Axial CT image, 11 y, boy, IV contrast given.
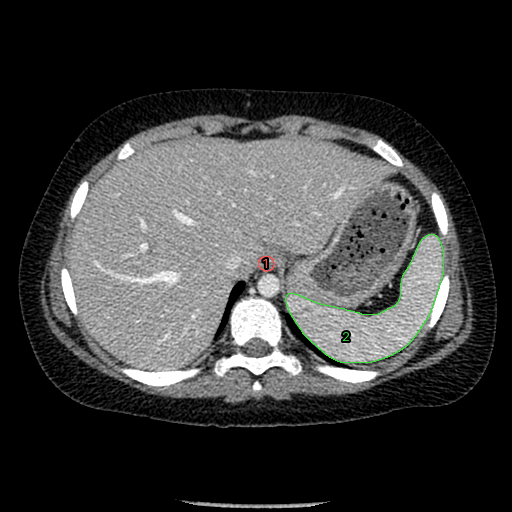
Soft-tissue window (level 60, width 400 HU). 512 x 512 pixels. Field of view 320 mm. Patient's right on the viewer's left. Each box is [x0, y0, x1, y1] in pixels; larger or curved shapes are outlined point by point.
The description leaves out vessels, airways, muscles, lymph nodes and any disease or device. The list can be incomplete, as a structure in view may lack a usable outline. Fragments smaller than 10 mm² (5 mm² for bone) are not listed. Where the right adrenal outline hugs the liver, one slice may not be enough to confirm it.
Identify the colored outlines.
1: esophagus
2: spleen
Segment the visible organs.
- Liver: outline 292,136 335,144 384,162 397,172 368,186 345,210 319,250 310,253 267,250 260,253 249,274 232,286 209,342 186,364 172,369 150,369 131,365 105,351 82,322 68,265 69,242 75,220 99,180 124,160 165,142 200,138 261,140
- Right lung: [230, 283, 242, 300]
- Spinal canal: outline 252,340 260,340 265,344 266,351 264,354 259,356 253,356 248,353 247,344
- Esophagus: [258, 256, 274, 271]
- Spleen: outline 428,234 436,235 442,246 442,278 428,317 405,347 371,362 340,362 326,355 302,333 286,305 288,293 362,314 377,314 398,301 402,275 419,242
- Stomach: outline 383,181 403,187 411,196 416,210 411,241 391,278 373,295 354,304 322,301 289,289 286,274 290,263 316,256 324,250 352,205 368,189
- Bones: outline 63,270 66,270 69,275 75,299 75,312 70,308 64,296 61,282 61,275; outline 83,183 87,184 87,193 79,210 74,216 72,216 70,209 72,201 75,193; [118, 144, 133, 158]; outline 127,370 139,370 145,372 186,372 190,370 196,371 193,375 181,379 175,383 171,383 169,385 156,386 149,385 134,379 126,373; outline 274,352 279,352 284,356 292,356 297,359 301,364 300,370 295,374 291,374 284,367 280,365 273,365 268,367 261,373 257,374 246,367 236,365 231,366 222,375 219,375 215,371 216,363 218,361 230,358 234,355 239,354 249,358 260,358 269,356; outline 251,298 268,302 277,313 280,322 280,335 278,341 274,345 258,336 253,336 242,344 239,344 236,342 232,334 232,314 234,309 242,301; outline 323,367 368,371 373,372 374,375 366,381 350,382 337,379 324,373 320,370 320,368; outline 379,140 390,147 395,152 401,161 401,165 395,165 391,163 374,149; outline 446,277 449,282 447,298 439,317 435,323 430,326 429,324 431,320 432,309 440,285 443,279; outline 434,194 437,195 441,200 446,213 448,224 445,233 443,233 440,229 432,207 431,200
- Skin surface: outline 187,88 358,94 402,109 435,137 454,163 473,200 495,282 497,320 493,346 479,379 465,395 445,405 411,407 341,423 207,427 88,407 65,395 50,381 30,345 18,295 20,255 44,191 74,140 100,114 138,96